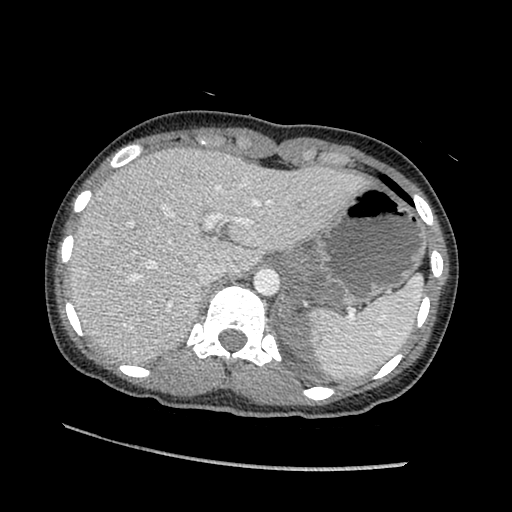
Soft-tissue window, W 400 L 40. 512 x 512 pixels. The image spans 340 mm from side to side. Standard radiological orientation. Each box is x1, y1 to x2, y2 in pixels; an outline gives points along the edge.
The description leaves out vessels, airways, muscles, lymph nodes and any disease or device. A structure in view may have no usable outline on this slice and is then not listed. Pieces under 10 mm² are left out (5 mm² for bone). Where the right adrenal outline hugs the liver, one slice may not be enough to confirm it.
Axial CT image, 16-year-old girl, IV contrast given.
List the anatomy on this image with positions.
Spinal canal: outline [228, 328, 240, 330, 246, 337, 246, 342, 244, 345, 237, 350, 233, 351, 226, 349, 222, 346, 219, 341, 218, 335, 220, 331]
Left lung: outline [384, 178, 387, 178, 395, 183, 406, 194, 408, 199, 405, 199, 400, 196, 384, 180]
Liver: outline [175, 147, 226, 153, 275, 170, 332, 168, 367, 178, 371, 184, 354, 193, 302, 240, 279, 251, 264, 253, 255, 266, 242, 275, 222, 277, 206, 287, 202, 291, 197, 316, 179, 346, 148, 363, 117, 361, 105, 355, 90, 340, 73, 302, 70, 268, 76, 234, 86, 207, 108, 177, 139, 158]
Spleen: outline [417, 273, 423, 277, 423, 286, 411, 331, 400, 348, 362, 375, 345, 380, 329, 377, 314, 356, 308, 328, 309, 312, 314, 308, 324, 308, 353, 317, 379, 297, 399, 291]
Stomach: outline [370, 187, 384, 190, 418, 218, 424, 229, 425, 246, 416, 268, 403, 282, 379, 295, 349, 304, 322, 275, 314, 237, 352, 198]
Bones: outline [68, 236, 71, 236, 73, 239, 72, 251, 70, 258, 67, 261, 63, 261, 61, 256, 61, 248, 64, 240]; outline [67, 303, 70, 303, 73, 306, 80, 323, 82, 332, 81, 335, 78, 334, 73, 328, 68, 319, 65, 310]; outline [85, 191, 90, 192, 90, 198, 83, 209, 76, 211, 74, 209, 75, 201, 78, 196]; outline [129, 146, 138, 146, 139, 153, 127, 163, 114, 167, 111, 164, 111, 162, 115, 155, 123, 148]; outline [122, 365, 136, 365, 147, 370, 149, 373, 146, 376, 142, 377, 129, 376, 119, 368]; outline [235, 287, 243, 292, 248, 290, 263, 304, 262, 338, 268, 334, 273, 337, 281, 358, 279, 361, 272, 358, 258, 365, 249, 359, 233, 357, 232, 354, 240, 350, 247, 341, 247, 336, 240, 329, 223, 329, 218, 334, 218, 341, 229, 353, 228, 357, 211, 354, 202, 358, 188, 346, 187, 341, 194, 325, 197, 323, 204, 325, 211, 300, 224, 288]; outline [316, 386, 329, 388, 333, 391, 333, 393, 328, 397, 320, 400, 312, 399, 304, 393, 305, 390]; outline [398, 354, 401, 355, 401, 358, 397, 365, 390, 372, 380, 378, 374, 378, 374, 376, 380, 369, 394, 356]; outline [416, 195, 423, 199, 431, 211, 432, 222, 430, 224, 426, 223, 421, 218, 416, 209, 414, 201, 414, 196]; outline [425, 297, 429, 300, 429, 310, 423, 323, 420, 326, 418, 326, 417, 313, 419, 311, 419, 307, 421, 305, 422, 300]; outline [433, 251, 436, 251, 441, 256, 443, 262, 442, 271, 438, 276, 434, 275, 431, 269, 431, 254]
Skin surface: outline [183, 110, 230, 112, 278, 124, 314, 124, 357, 132, 392, 147, 425, 177, 453, 232, 457, 249, 457, 287, 439, 346, 424, 372, 405, 392, 363, 413, 346, 417, 251, 419, 217, 411, 175, 409, 150, 399, 126, 395, 82, 374, 62, 355, 50, 328, 44, 293, 46, 247, 58, 208, 76, 179, 118, 136, 141, 122]